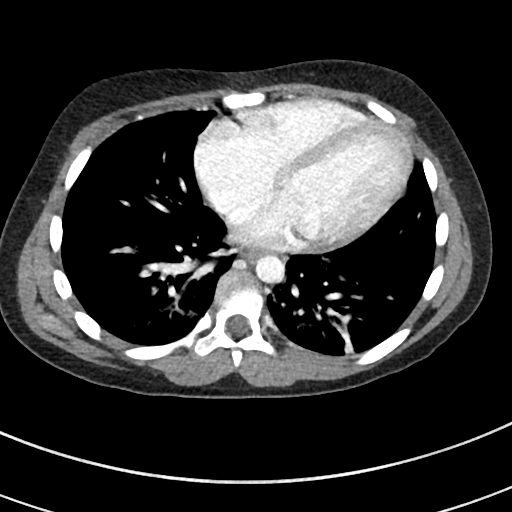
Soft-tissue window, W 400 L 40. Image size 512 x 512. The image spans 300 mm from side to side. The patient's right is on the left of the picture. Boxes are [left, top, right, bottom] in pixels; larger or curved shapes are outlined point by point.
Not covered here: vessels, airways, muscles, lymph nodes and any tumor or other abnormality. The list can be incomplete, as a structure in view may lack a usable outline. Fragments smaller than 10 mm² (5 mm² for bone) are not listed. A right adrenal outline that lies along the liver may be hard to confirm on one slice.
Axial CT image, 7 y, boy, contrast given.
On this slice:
Right lung: outline 191,111 213,114 195,137 191,166 201,204 225,228 220,236 222,245 200,257 192,257 179,243 175,243 173,248 181,255 181,260 159,259 136,266 136,275 140,279 155,279 144,292 145,296 152,298 162,285 166,288 165,298 168,301 157,309 159,313 166,313 170,321 176,314 183,321 192,322 193,326 184,335 165,343 129,341 102,326 86,310 72,288 62,259 62,220 66,201 94,152 120,130 172,112 with a hole 177,174 188,187 186,197 177,184 with a hole 149,191 157,195 172,213 157,210 141,196 with a hole 119,198 131,202 132,207 122,205 117,200 with a hole 134,243 140,248 136,255 107,253 112,247; [170, 274, 186, 289]; outline 227,258 231,259 231,263 224,271 218,273 215,276 213,296 211,298 211,302 204,312 200,314 190,307 181,307 180,301 188,285 193,280 198,282 209,274 213,275 216,271 216,268 224,259
Heart: outline 294,96 320,96 363,108 399,129 409,141 414,156 409,180 391,208 355,239 320,253 286,252 233,239 224,221 203,198 193,167 198,138 215,118 232,110
Spinal canal: [225, 314, 250, 337]
Esophagus: [240, 248, 262, 262]
Left lung: outline 419,167 431,197 435,231 431,270 409,312 386,337 370,347 357,350 350,327 355,321 364,319 355,315 350,305 340,303 338,308 334,308 317,301 306,308 302,305 291,310 296,320 293,326 297,330 318,330 323,340 337,334 341,342 336,343 341,351 331,353 325,349 312,349 291,339 277,323 285,318 272,313 268,306 270,300 282,310 288,307 276,296 276,292 285,286 296,300 300,297 298,285 294,281 289,282 290,260 293,257 316,257 326,271 334,255 351,249 366,238 406,196 410,178 with a hole 338,273 351,282 341,282 336,277 with a hole 329,291 362,293 366,297 362,302 349,298 326,302 322,296
Bones: [49, 216, 62, 250]; [53, 270, 71, 299]; outline 88,149 89,155 87,160 73,182 69,187 66,188 65,180 70,166 82,151; outline 76,312 84,313 98,325 98,339 93,338 87,334 78,325 75,319; outline 206,314 210,318 209,326 198,331 193,336 193,341 189,346 185,344 178,345 168,353 160,357 151,359 138,359 131,357 126,353 128,350 134,348 163,346 177,342 187,337; outline 248,289 255,290 261,297 260,313 257,319 260,329 259,332 263,340 271,346 273,351 268,353 257,349 246,350 236,345 233,347 218,346 205,355 198,354 195,346 200,339 206,337 215,327 216,315 224,307 223,303 230,298 233,292 with a hole 235,313 244,315 249,320 253,330 253,333 249,337 237,343 224,333 226,318; [224, 93, 263, 108]; [232, 351, 241, 365]; outline 405,329 409,331 407,335 391,351 375,361 369,363 359,363 361,358 367,352 394,334; [368, 102, 395, 122]; [423, 159, 437, 190]; outline 439,266 441,266 443,269 442,279 436,292 429,299 427,299 424,297 423,294 424,289 432,272; [436, 213, 448, 244]
Skin surface: outline 331,58 384,66 405,75 422,89 453,129 485,198 492,246 485,292 469,318 429,355 409,367 364,385 317,395 247,399 146,395 91,383 54,367 27,349 1,321 1,225 52,125 82,90 108,76 144,69 242,71